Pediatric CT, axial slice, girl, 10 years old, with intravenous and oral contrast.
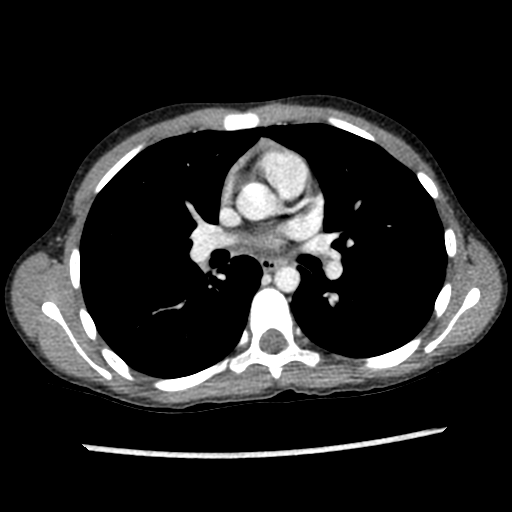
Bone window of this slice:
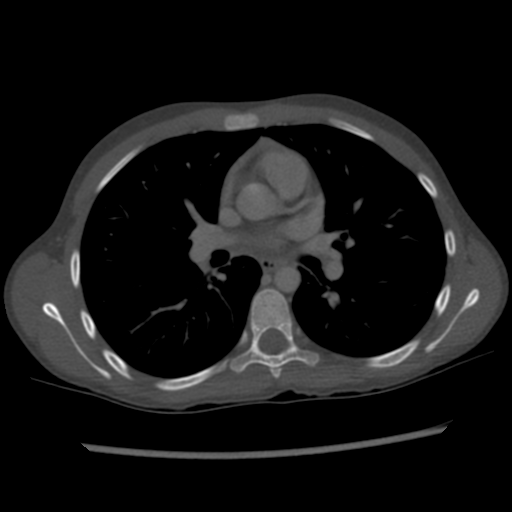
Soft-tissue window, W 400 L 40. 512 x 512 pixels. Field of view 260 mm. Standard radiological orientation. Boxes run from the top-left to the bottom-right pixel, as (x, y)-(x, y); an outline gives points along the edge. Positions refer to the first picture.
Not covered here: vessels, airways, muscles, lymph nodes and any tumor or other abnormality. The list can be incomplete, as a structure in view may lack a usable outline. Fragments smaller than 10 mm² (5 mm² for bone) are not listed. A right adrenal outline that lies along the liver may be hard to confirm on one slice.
Outlined structures:
| Structure | Location |
|---|---|
| Right lung | outline (253, 128) (256, 141) (232, 163) (223, 179) (217, 221) (207, 221) (191, 201) (183, 201) (195, 223) (188, 236) (191, 241) (188, 255) (208, 280) (213, 276) (222, 281) (226, 278) (210, 264) (216, 250) (226, 251) (230, 259) (249, 256) (261, 269) (259, 285) (249, 303) (239, 339) (221, 359) (194, 373) (158, 377) (140, 371) (129, 365) (108, 344) (96, 327) (84, 299) (80, 281) (80, 242) (90, 209) (102, 189) (150, 146) (167, 138) (206, 130) (236, 132) with a hole (183, 299) (186, 303) (180, 310) (165, 310) (153, 316) (150, 313) |
| Thymus | outline (262, 137) (276, 142) (279, 145) (271, 145) (261, 149) (253, 154) (240, 167) (231, 171) (230, 169) (235, 162) (251, 149) |
| Left lung | outline (298, 124) (325, 124) (376, 144) (414, 174) (433, 202) (443, 229) (445, 274) (426, 322) (412, 338) (394, 349) (369, 357) (336, 353) (314, 342) (294, 316) (292, 298) (302, 280) (299, 270) (301, 257) (316, 258) (324, 275) (331, 281) (337, 280) (344, 271) (342, 254) (333, 246) (341, 232) (324, 229) (326, 199) (309, 162) (294, 149) (256, 134) (258, 128) with a hole (328, 290) (340, 296) (340, 301) (333, 308) (321, 296) |
| Vertebral canal | (260, 330)-(284, 353) |
| Esophagus | (260, 256)-(278, 272) |
| Bone | outline (45, 302) (52, 302) (57, 307) (76, 343) (93, 363) (106, 370) (110, 374) (109, 378) (106, 378) (95, 369) (78, 352) (64, 328) (58, 322) (43, 312) (42, 305); (70, 251)-(79, 286); (80, 310)-(95, 338); outline (136, 148) (139, 148) (138, 151) (100, 189) (97, 189) (97, 185) (108, 171) (126, 154); (103, 350)-(130, 378); outline (224, 362) (225, 367) (222, 370) (215, 371) (206, 379) (191, 387) (175, 391) (167, 391) (161, 389) (157, 385) (165, 380) (183, 378) (196, 374) (211, 367) (216, 369); (224, 114)-(258, 129); outline (265, 288) (278, 291) (285, 299) (291, 319) (293, 342) (300, 350) (317, 355) (318, 360) (314, 365) (299, 360) (291, 360) (281, 366) (278, 377) (274, 377) (269, 368) (261, 363) (251, 363) (239, 372) (230, 367) (232, 361) (250, 347) (253, 336) (250, 326) (252, 304) (256, 295) with a hole (270, 327) (278, 329) (290, 343) (286, 350) (275, 355) (263, 352) (258, 346) (260, 336); outline (331, 119) (347, 122) (353, 126) (364, 130) (370, 134) (372, 138) (369, 139) (363, 137) (339, 127) (335, 125) (330, 120); outline (415, 340) (418, 342) (416, 348) (398, 364) (385, 368) (372, 368) (369, 366) (370, 360) (372, 358) (396, 350); (418, 173)-(437, 196); outline (473, 288) (476, 288) (479, 291) (478, 300) (472, 306) (464, 310) (457, 317) (451, 329) (433, 349) (430, 351) (426, 351) (426, 346) (438, 338) (447, 328) (462, 306) (466, 296); (435, 285)-(450, 315); (445, 230)-(455, 255) |
| Body surface (skin) | outline (307, 94) (338, 96) (372, 108) (404, 126) (428, 149) (464, 210) (496, 251) (510, 278) (510, 293) (487, 333) (463, 354) (398, 387) (329, 396) (288, 393) (255, 403) (206, 404) (184, 409) (138, 408) (114, 401) (65, 381) (42, 365) (14, 329) (4, 305) (3, 287) (20, 255) (54, 220) (76, 171) (89, 152) (122, 124) (163, 106) (188, 102) (251, 102) |